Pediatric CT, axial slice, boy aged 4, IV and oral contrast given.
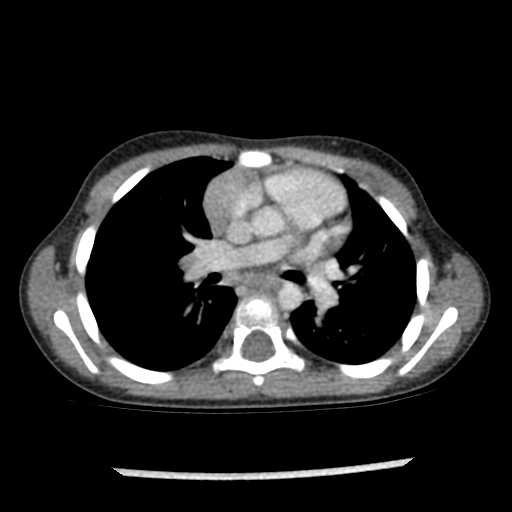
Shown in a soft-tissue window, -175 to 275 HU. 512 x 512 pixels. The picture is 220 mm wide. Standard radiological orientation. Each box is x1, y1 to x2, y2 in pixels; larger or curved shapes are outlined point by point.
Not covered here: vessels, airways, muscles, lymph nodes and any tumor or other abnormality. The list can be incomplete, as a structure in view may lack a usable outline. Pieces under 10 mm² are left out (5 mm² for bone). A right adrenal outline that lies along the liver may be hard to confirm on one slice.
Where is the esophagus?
At x1=250 y1=273 x2=281 y2=291.
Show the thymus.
Outline [237, 166, 247, 166, 257, 169, 259, 170, 259, 176, 246, 183, 239, 190, 223, 232, 214, 237, 212, 226, 204, 206, 206, 188, 213, 179].
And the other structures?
- Spinal canal: x1=242 y1=330 x2=274 y2=361
- Right lung: outline [199, 156, 228, 162, 229, 166, 213, 176, 203, 192, 201, 207, 210, 236, 195, 237, 185, 233, 183, 235, 192, 247, 180, 257, 177, 266, 182, 273, 181, 281, 190, 284, 197, 294, 202, 291, 202, 284, 210, 274, 218, 274, 217, 285, 230, 288, 236, 302, 218, 338, 201, 357, 175, 369, 150, 369, 124, 357, 102, 333, 86, 290, 88, 263, 98, 230, 115, 204, 152, 172]
- Left lung: outline [347, 179, 366, 193, 399, 231, 411, 251, 415, 266, 415, 299, 405, 326, 385, 351, 362, 363, 336, 361, 313, 351, 296, 334, 291, 320, 294, 311, 310, 302, 315, 309, 313, 322, 322, 327, 329, 312, 340, 304, 340, 291, 354, 285, 358, 281, 355, 276, 365, 266, 362, 255, 345, 267, 338, 256, 354, 229, 352, 205, 345, 184]
- Heart: outline [294, 167, 320, 170, 342, 184, 349, 216, 344, 239, 305, 267, 288, 260, 248, 267, 239, 264, 225, 248, 223, 240, 240, 194, 251, 182]
- Skeleton: outline [58, 310, 61, 310, 67, 316, 69, 324, 76, 339, 84, 353, 97, 369, 96, 372, 93, 372, 88, 368, 73, 342, 66, 333, 56, 325, 54, 321, 54, 314]; x1=75 y1=227 x2=94 y2=272; x1=77 y1=294 x2=98 y2=342; outline [111, 358, 123, 360, 146, 370, 165, 373, 169, 375, 170, 378, 165, 382, 157, 384, 140, 382, 122, 373, 111, 363]; outline [144, 168, 148, 169, 147, 172, 129, 190, 114, 201, 113, 195, 119, 187, 128, 178]; outline [252, 299, 262, 299, 269, 303, 271, 319, 280, 330, 283, 344, 293, 355, 303, 361, 303, 367, 300, 370, 290, 367, 277, 367, 265, 373, 252, 374, 238, 369, 216, 370, 214, 368, 214, 364, 232, 355, 234, 330, 238, 326, 238, 308, 242, 303, 245, 305] with a hole [253, 329, 263, 330, 270, 336, 274, 344, 275, 353, 263, 362, 246, 360, 240, 354, 244, 338]; x1=240 y1=151 x2=270 y2=166; x1=254 y1=376 x2=262 y2=383; x1=287 y1=330 x2=293 y2=338; x1=341 y1=359 x2=391 y2=378; x1=380 y1=197 x2=406 y2=234; outline [450, 307, 455, 308, 457, 311, 457, 317, 455, 321, 431, 343, 423, 355, 408, 371, 401, 374, 399, 371, 425, 345, 438, 325, 444, 312]; x1=402 y1=315 x2=424 y2=351; x1=417 y1=259 x2=429 y2=305
- Outer skin contour: outline [165, 130, 194, 130, 250, 138, 339, 136, 370, 144, 392, 156, 411, 175, 438, 222, 471, 255, 485, 276, 489, 308, 472, 345, 452, 369, 429, 385, 396, 397, 357, 405, 174, 410, 109, 401, 72, 383, 42, 353, 25, 323, 19, 299, 24, 267, 36, 247, 64, 215, 90, 171, 106, 154, 130, 139]